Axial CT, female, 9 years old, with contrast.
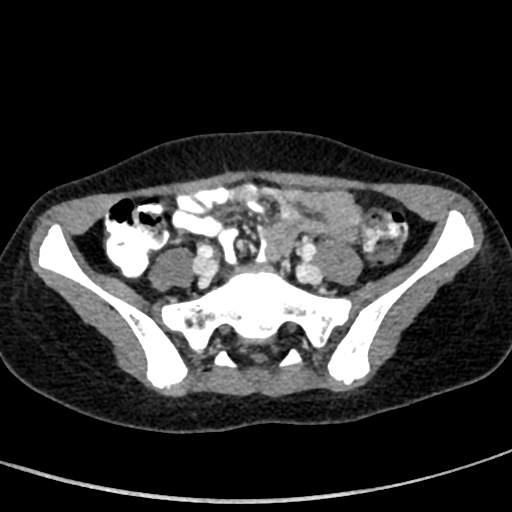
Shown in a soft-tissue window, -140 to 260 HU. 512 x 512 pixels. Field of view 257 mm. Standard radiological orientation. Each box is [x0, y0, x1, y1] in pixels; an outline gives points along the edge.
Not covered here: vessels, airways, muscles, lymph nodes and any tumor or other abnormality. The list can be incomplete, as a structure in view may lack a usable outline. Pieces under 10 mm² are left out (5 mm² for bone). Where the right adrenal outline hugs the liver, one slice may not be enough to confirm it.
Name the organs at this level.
Large intestine and small intestine.
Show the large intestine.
Outline 161,195 173,196 176,204 167,222 169,229 167,242 161,249 149,251 147,267 140,275 126,276 110,260 105,250 105,212 116,201 127,196; [360, 206, 407, 265].
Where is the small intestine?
Outline 247,182 272,187 352,192 364,209 358,220 360,244 345,243 320,234 299,233 287,257 260,261 255,258 260,248 256,224 263,218 250,208 240,208 219,219 239,230 233,241 238,262 230,264 224,259 223,248 216,238 179,233 173,227 170,218 177,206 177,194.
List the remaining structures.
- Skeleton: outline 55,224 60,227 72,257 85,275 104,291 145,314 163,332 187,369 179,382 169,387 155,386 147,377 145,352 121,314 89,288 39,264 40,247 48,231; outline 261,271 276,274 288,284 312,295 348,300 351,306 347,319 335,325 319,347 311,342 300,324 291,320 282,322 264,338 244,337 230,324 222,323 213,329 207,343 199,350 190,345 181,331 173,330 164,323 161,315 164,306 196,300 238,274; [215, 351, 234, 367]; [280, 349, 300, 366]; outline 453,210 462,215 470,230 473,246 441,263 410,285 387,310 372,338 367,352 367,373 349,384 337,380 330,374 328,364 359,313 403,283 424,263 442,234 449,213
- Outer skin contour: outline 265,129 327,136 386,158 442,172 470,187 510,236 510,358 487,376 467,386 357,421 328,425 259,424 185,435 144,432 91,419 35,392 1,365 1,246 36,200 57,186 162,142 201,133